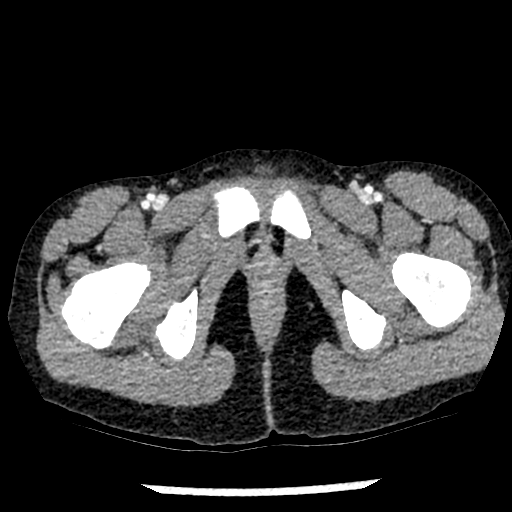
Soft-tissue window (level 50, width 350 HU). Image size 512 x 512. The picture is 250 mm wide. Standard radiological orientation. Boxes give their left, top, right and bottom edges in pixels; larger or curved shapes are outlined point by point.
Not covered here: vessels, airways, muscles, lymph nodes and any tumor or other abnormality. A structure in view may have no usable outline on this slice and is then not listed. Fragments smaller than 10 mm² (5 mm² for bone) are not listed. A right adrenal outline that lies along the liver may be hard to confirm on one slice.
Axial CT, female, 8 years old, IV contrast given.
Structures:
Right proximal femur: outline (126, 262) (146, 265) (150, 271) (149, 284) (115, 333) (109, 347) (93, 348) (73, 335) (61, 313) (62, 306) (80, 277)
Urinary bladder: left=256, top=225, right=267, bottom=235
Rectum: left=257, top=281, right=277, bottom=307
Left proximal femur: outline (402, 253) (417, 253) (450, 261) (464, 269) (470, 283) (469, 300) (464, 312) (455, 321) (443, 327) (430, 325) (396, 287) (392, 280) (392, 268) (396, 258)
Other bones: left=155, top=290, right=197, bottom=359; left=214, top=187, right=259, bottom=236; left=270, top=191, right=310, bottom=238; left=342, top=290, right=385, bottom=349
Skin surface: outline (238, 149) (298, 150) (349, 165) (395, 160) (425, 162) (450, 168) (481, 188) (510, 225) (510, 301) (489, 359) (468, 391) (421, 417) (368, 433) (330, 438) (271, 437) (253, 443) (219, 446) (157, 439) (113, 429) (63, 409) (43, 395) (22, 358) (10, 322) (10, 299) (18, 257) (37, 218) (58, 198) (87, 184) (169, 172) (214, 154)